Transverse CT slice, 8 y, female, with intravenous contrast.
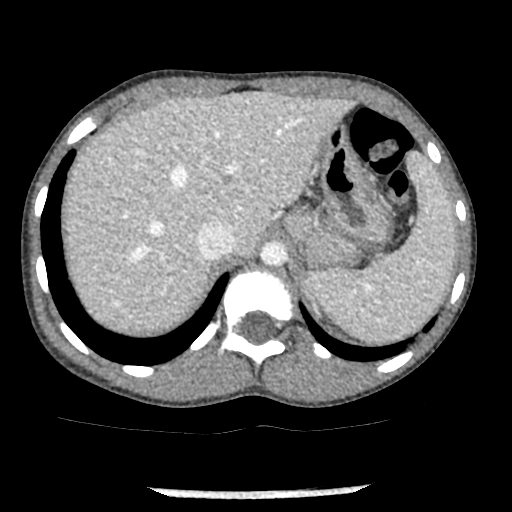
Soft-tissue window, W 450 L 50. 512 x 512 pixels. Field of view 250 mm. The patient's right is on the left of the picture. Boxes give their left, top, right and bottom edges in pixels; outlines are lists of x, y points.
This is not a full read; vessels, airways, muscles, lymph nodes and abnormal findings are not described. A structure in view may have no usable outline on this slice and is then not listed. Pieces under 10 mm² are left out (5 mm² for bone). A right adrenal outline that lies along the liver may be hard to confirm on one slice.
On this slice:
Spinal canal: outline (252, 311) (260, 311) (266, 313) (273, 323) (273, 333) (271, 337) (266, 342) (261, 344) (253, 344) (248, 341) (241, 330) (244, 318)
Right lung: outline (70, 152) (74, 155) (65, 172) (59, 204) (61, 254) (65, 279) (81, 309) (94, 324) (112, 334) (136, 340) (165, 336) (185, 324) (204, 305) (216, 283) (226, 276) (223, 291) (207, 324) (182, 351) (164, 361) (138, 365) (121, 363) (101, 355) (72, 330) (56, 306) (48, 283) (40, 225) (52, 179)
Left lung: outline (304, 312) (306, 312) (308, 316) (328, 336) (338, 342) (342, 342) (350, 346) (359, 346) (361, 348) (383, 348) (385, 346) (391, 346) (393, 344) (399, 344) (402, 342) (404, 343) (403, 347) (399, 352) (379, 359) (368, 359) (362, 361) (359, 359) (347, 359) (341, 357) (333, 353) (316, 338) (308, 326)
Liver: outline (240, 92) (358, 102) (339, 116) (321, 140) (299, 196) (289, 205) (270, 211) (269, 226) (253, 254) (243, 257) (234, 252) (236, 234) (222, 217) (210, 214) (198, 224) (196, 245) (206, 264) (205, 285) (194, 307) (177, 324) (153, 335) (122, 333) (102, 324) (82, 303) (64, 252) (62, 210) (74, 161) (101, 133) (163, 100) (207, 98)
Spleen: outline (414, 150) (429, 161) (451, 203) (456, 230) (453, 269) (441, 302) (419, 328) (396, 341) (369, 343) (339, 327) (301, 282) (319, 271) (362, 271) (372, 261) (393, 253) (405, 242) (418, 218) (417, 195) (406, 164) (406, 153)
Stomach: outline (338, 123) (345, 127) (351, 151) (373, 186) (377, 199) (390, 213) (391, 229) (381, 249) (367, 253) (354, 265) (310, 269) (306, 248) (316, 232) (312, 213) (326, 205) (322, 160) (316, 154) (327, 134)
Pancreas: outline (294, 212) (304, 212) (312, 219) (314, 227) (313, 234) (306, 241) (290, 239) (284, 230) (282, 225) (283, 217)
Large intestine: outline (362, 106) (373, 108) (397, 120) (407, 128) (415, 140) (414, 147) (404, 153) (404, 165) (410, 182) (410, 200) (399, 210) (389, 205) (375, 189) (375, 176) (363, 169) (353, 150) (348, 127) (355, 111)
Left adrenal gland: outline (301, 288) (310, 292) (314, 296) (320, 310) (320, 318) (317, 317) (310, 302) (303, 293)
Bones: left=34, top=186, right=47, bottom=216; left=35, top=256, right=47, bottom=291; outline (61, 323) (66, 325) (81, 341) (88, 350) (87, 353) (80, 351) (67, 339) (61, 330); left=67, top=117, right=95, bottom=143; left=123, top=366, right=153, bottom=377; left=191, top=321, right=219, bottom=350; outline (254, 271) (267, 272) (278, 278) (289, 294) (291, 304) (291, 316) (288, 319) (278, 319) (266, 311) (256, 309) (246, 312) (231, 327) (233, 332) (254, 345) (261, 345) (270, 340) (277, 340) (283, 344) (284, 349) (280, 353) (269, 355) (259, 363) (240, 351) (226, 348) (221, 350) (222, 343) (228, 334) (224, 308) (224, 296) (228, 286) (239, 274); left=313, top=343, right=330, bottom=358; left=378, top=352, right=412, bottom=372; left=427, top=142, right=440, bottom=163; left=451, top=273, right=464, bottom=303; left=455, top=200, right=465, bottom=220
Skin surface: outline (157, 70) (343, 72) (377, 80) (397, 91) (412, 105) (449, 152) (469, 195) (476, 231) (475, 271) (469, 295) (446, 335) (418, 366) (378, 391) (337, 405) (303, 407) (262, 397) (241, 397) (202, 406) (167, 407) (138, 401) (90, 383) (68, 371) (49, 354) (32, 325) (23, 288) (22, 226) (30, 188) (56, 138) (81, 109) (120, 83)